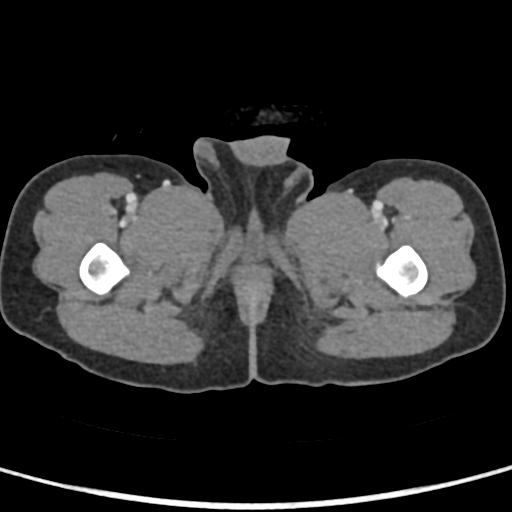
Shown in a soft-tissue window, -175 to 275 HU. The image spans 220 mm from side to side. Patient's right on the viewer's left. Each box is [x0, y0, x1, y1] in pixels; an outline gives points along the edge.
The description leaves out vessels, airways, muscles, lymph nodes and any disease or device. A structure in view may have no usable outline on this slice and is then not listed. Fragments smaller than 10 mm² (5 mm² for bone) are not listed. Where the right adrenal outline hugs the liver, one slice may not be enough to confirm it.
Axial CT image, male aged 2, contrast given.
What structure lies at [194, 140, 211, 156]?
Gonad (testis).
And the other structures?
Skeleton: [79, 243, 129, 294]; [377, 245, 427, 296]
Outer skin contour: outline 261,128 280,135 320,180 328,180 357,164 398,158 439,162 469,178 491,211 510,284 507,307 488,341 469,353 424,372 388,383 360,386 253,384 226,390 182,393 133,386 101,377 1,322 1,230 18,195 39,172 62,160 92,154 144,156 186,170 192,164 194,154 191,146 197,137 208,135 212,138